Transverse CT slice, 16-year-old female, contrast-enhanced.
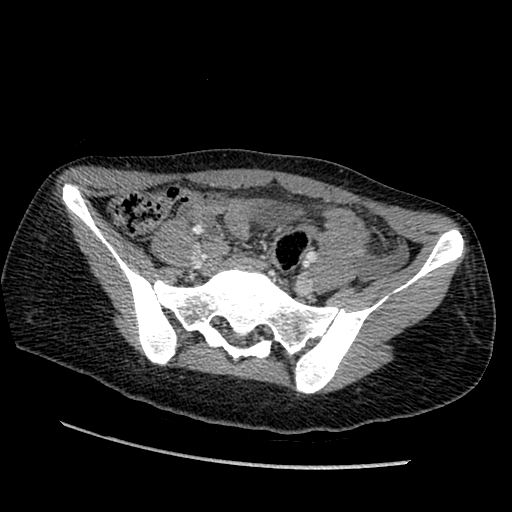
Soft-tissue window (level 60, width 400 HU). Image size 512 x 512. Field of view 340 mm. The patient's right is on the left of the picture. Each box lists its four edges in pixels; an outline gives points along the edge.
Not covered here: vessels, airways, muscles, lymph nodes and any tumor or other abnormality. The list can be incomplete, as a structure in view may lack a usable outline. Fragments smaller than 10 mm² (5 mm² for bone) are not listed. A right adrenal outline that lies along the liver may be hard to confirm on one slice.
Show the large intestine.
Outline (171, 185) (179, 185) (181, 187) (179, 196) (155, 230) (149, 235) (131, 238) (119, 232) (110, 223) (106, 215) (106, 204) (114, 196) (128, 191) (154, 193); left=271, top=225, right=311, bottom=273.
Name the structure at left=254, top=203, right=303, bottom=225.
Urinary bladder.
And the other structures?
- Small intestine: outline (185, 188) (211, 189) (229, 198) (271, 200) (255, 207) (253, 216) (248, 222) (249, 239) (247, 241) (237, 239) (228, 229) (225, 215) (218, 214) (215, 219) (229, 249) (224, 254) (214, 255) (201, 249) (199, 241) (203, 229) (198, 223) (178, 220) (174, 217) (180, 207) (180, 195); left=308, top=208, right=370, bottom=256
- Bones: outline (66, 184) (76, 187) (95, 226) (120, 259) (152, 287) (158, 280) (174, 287) (203, 286) (223, 271) (237, 269) (266, 276) (292, 299) (311, 307) (336, 307) (347, 313) (369, 308) (387, 297) (362, 322) (333, 376) (313, 392) (297, 388) (296, 365) (319, 343) (321, 337) (309, 337) (302, 347) (290, 353) (275, 339) (274, 332) (266, 323) (259, 323) (240, 334) (223, 315) (216, 314) (210, 319) (210, 326) (238, 349) (249, 348) (262, 340) (270, 342) (269, 352) (264, 357) (240, 355) (234, 358) (222, 346) (211, 346) (199, 330) (186, 329) (175, 313) (161, 304) (161, 311) (176, 340) (174, 353) (169, 359) (165, 363) (154, 362) (139, 341) (130, 283) (109, 248) (67, 206) (63, 199); outline (453, 229) (459, 232) (463, 240) (463, 248) (460, 256) (429, 271) (425, 275) (419, 277) (415, 281) (400, 290) (394, 291) (406, 284) (422, 268) (441, 236)
- Skin surface: outline (215, 148) (240, 148) (327, 160) (398, 190) (438, 202) (463, 216) (481, 246) (495, 307) (491, 354) (474, 386) (455, 401) (415, 417) (370, 423) (339, 433) (279, 435) (211, 425) (161, 411) (21, 348) (12, 332) (1, 296) (1, 265) (28, 205) (45, 179) (60, 166) (84, 156) (163, 156)